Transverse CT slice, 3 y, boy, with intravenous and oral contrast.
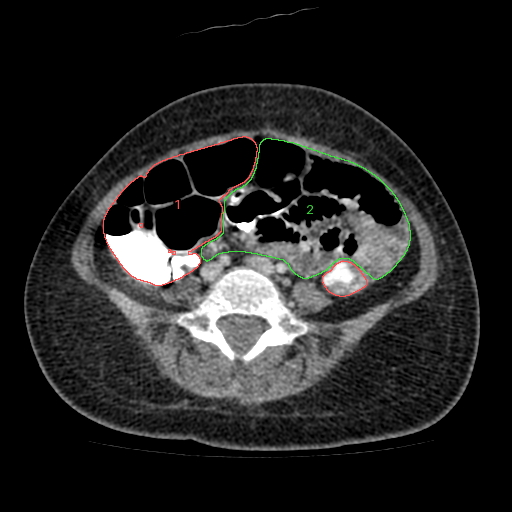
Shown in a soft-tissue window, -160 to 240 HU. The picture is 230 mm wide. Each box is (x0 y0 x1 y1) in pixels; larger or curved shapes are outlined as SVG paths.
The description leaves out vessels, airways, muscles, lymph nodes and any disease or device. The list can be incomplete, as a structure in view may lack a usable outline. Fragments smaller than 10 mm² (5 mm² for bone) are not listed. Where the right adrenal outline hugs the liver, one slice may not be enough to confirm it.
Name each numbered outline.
1: large intestine
2: small intestine
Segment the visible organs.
The large intestine is at outline M242 136L251 138L256 144L253 169L244 182L219 200L222 206L221 231L188 252L199 256L198 266L162 285L131 276L109 248L103 233L104 216L120 192L138 176L144 177L154 164L162 160Z; outline M343 260L351 262L361 271L366 279V285L349 295L339 296L329 292L326 289L322 282V276L329 271L336 263Z; 29.5 cm². Small intestine: outline M265 138L293 142L353 162L374 174L392 191L409 223L410 240L404 255L389 272L374 279L352 260L340 258L321 273L302 278L282 259L256 253L229 251L207 261L203 259L202 246L223 232L225 198L251 178L259 144Z; 38.0 cm². The bones are at outline M235 270H249L266 278L272 284L281 304L298 322L306 326V331L287 343L266 346L246 360L243 357L261 335L272 327L271 324L265 317L254 313L229 312L220 315L215 325L234 354L231 359L216 344L194 336L175 321L182 314L199 310L224 276Z. Skin surface at outline M254 82L314 86L338 94L371 113L415 153L455 217L469 253L477 287L478 347L470 378L459 399L445 415L421 431L386 441L305 451H231L190 442L141 437L110 429L79 413L53 389L36 360L24 314L26 279L46 227L71 190L124 134L163 106L203 89Z.